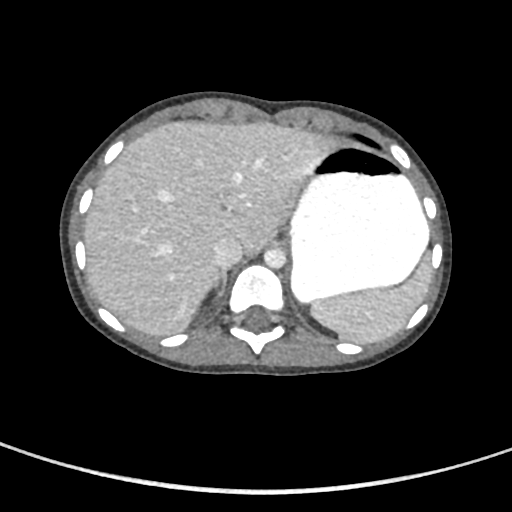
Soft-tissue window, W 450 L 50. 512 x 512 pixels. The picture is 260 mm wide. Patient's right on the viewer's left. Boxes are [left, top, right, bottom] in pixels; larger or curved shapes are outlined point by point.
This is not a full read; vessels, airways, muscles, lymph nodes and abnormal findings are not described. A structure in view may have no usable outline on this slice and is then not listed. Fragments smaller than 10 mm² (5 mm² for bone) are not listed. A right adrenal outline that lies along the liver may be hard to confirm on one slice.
Axial CT, 5-year-old girl, contrast given.
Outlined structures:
| Structure | Location |
|---|---|
| Liver | outline 179,121 232,126 267,123 343,143 326,150 314,162 289,217 254,255 244,255 240,242 232,237 225,237 215,244 212,255 217,270 193,316 180,332 161,335 128,325 97,298 88,276 84,229 94,190 111,165 144,134 |
| Right adrenal gland | [214, 269, 226, 296] |
| Spinal canal | [244, 308, 270, 332] |
| Stomach | outline 343,145 379,154 401,169 425,214 428,241 413,270 396,285 359,289 302,303 290,286 290,219 318,160 331,149 |
| Spleen | outline 428,249 431,269 427,288 411,316 390,335 368,343 340,341 333,330 311,314 310,307 320,300 402,285 414,274 |
| Skeleton | [75, 242, 85, 268]; [79, 189, 92, 212]; [98, 308, 124, 331]; [104, 141, 123, 163]; [161, 334, 187, 346]; [230, 265, 282, 312]; outline 278,326 282,328 283,333 279,337 266,342 258,353 256,353 245,340 236,337 230,331 232,328 236,327 258,335 261,333 271,332; [337, 343, 361, 354]; [391, 145, 410, 167]; [407, 304, 427, 327]; [423, 198, 436, 218]; [431, 244, 441, 267] |
| Outer skin contour | outline 192,92 231,92 269,100 338,104 379,120 409,144 441,192 451,231 451,270 445,297 433,321 417,340 379,363 351,371 306,375 194,373 144,359 108,339 84,318 70,294 60,250 60,216 68,188 88,157 124,121 155,102 |